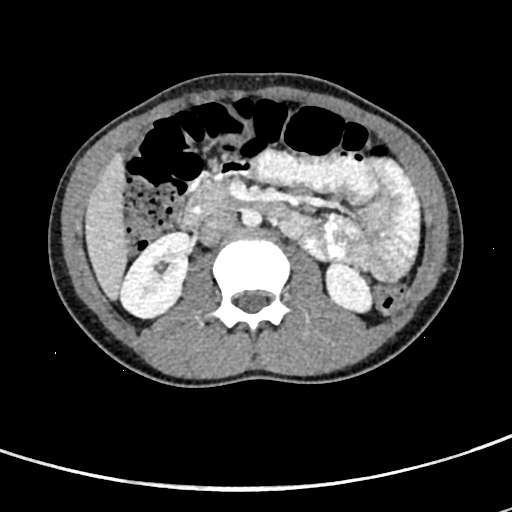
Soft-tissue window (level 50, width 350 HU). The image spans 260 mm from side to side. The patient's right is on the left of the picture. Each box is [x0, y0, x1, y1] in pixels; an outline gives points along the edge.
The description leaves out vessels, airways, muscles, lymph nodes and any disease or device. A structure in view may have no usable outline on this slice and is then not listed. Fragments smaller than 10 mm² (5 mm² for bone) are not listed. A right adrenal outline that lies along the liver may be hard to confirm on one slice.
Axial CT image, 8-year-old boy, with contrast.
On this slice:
| Label | Position |
|---|---|
| Liver | outline 117,152 121,156 123,166 121,211 126,260 117,295 112,299 103,289 92,265 85,217 94,186 |
| Right kidney | outline 173,232 183,232 189,236 187,269 179,297 167,310 153,317 143,318 133,315 120,301 124,278 135,260 149,245 |
| Gallbladder | [122, 136, 141, 159] |
| Large intestine | outline 234,96 294,101 333,110 367,128 377,140 388,146 390,153 369,157 361,151 338,147 327,155 308,155 293,150 280,140 249,158 237,152 223,151 217,140 196,142 192,148 203,158 204,167 188,183 184,194 185,206 179,214 177,228 158,236 130,259 124,218 124,170 125,163 142,144 148,126 155,119 192,104; [372, 283, 406, 316] |
| Duodenum | [180, 200, 233, 230]; [259, 202, 288, 219] |
| Small intestine | outline 277,142 303,156 328,157 341,150 361,153 366,158 390,158 402,167 415,195 419,220 417,252 402,278 383,281 347,263 318,259 278,225 290,211 324,220 331,214 337,214 359,221 361,216 357,209 341,195 271,185 243,175 233,175 228,184 204,183 191,196 186,196 190,183 205,170 215,174 224,162 253,159 |
| Pancreas | [190, 184, 228, 201] |
| Spinal canal | [239, 294, 266, 314] |
| Left kidney | [325, 263, 372, 313] |
| Bones | outline 239,240 270,242 282,252 289,264 287,278 277,295 264,289 245,289 238,291 230,299 233,305 249,314 257,313 277,299 286,308 277,323 263,319 254,327 244,321 228,326 215,313 222,303 222,292 214,274 214,263 226,246 |
| Skin surface | outline 227,72 297,73 346,88 418,132 433,149 449,177 463,231 461,266 455,284 424,331 396,356 370,371 340,381 317,384 250,380 200,388 168,385 128,369 104,352 75,322 56,290 48,258 50,211 60,179 78,149 108,122 159,92 195,77 |